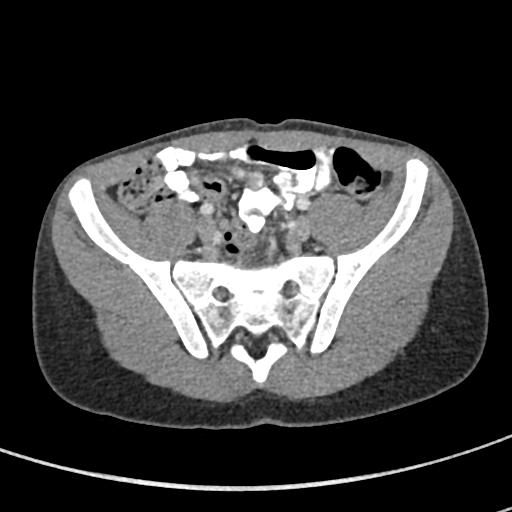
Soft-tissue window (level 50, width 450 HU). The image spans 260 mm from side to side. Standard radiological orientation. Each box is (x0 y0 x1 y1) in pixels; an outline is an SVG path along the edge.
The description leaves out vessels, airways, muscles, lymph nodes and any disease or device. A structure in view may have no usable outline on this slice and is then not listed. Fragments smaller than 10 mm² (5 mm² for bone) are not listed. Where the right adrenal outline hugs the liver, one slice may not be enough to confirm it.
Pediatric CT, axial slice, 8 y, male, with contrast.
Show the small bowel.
Outline M251 143L272 149L332 146V180L323 190L297 195L289 211L276 207L258 233L239 228L234 238L241 254L231 256L223 250V235L216 220H231L238 215V203L245 185L234 178L229 168L239 166L244 170L261 172L263 181L276 194L279 190L272 183V178L279 168L238 160H198L192 165V170L196 174L219 177L227 191L219 202L203 199L185 202L168 198L171 193L165 181L168 169L156 153L167 146L213 152Z.
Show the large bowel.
At (118 157 169 213); (237 230 257 246); (333 145 383 200).
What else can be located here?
- Bone: outline M81 179L89 181L102 217L127 247L146 259L170 263V280L191 311L206 346L205 357H196L187 349L163 306L129 265L108 253L88 235L69 199L70 190Z; outline M302 256H327L334 267L333 275L318 299L313 324L299 348L277 324L257 333L244 325H236L215 347L202 319L172 275L175 264L180 260L259 270Z with a hole M287 279L300 285V292L292 299L278 293Z with a hole M218 285L225 286L234 294L229 303H221L211 295Z; outline M271 344H281L286 348V351L270 366L267 375L262 382L256 381L253 377L251 368L245 362L235 358L231 352L232 348L235 345L241 346L255 362L265 356Z; outline M411 159H418L428 169L415 217L404 234L370 266L357 283L325 349L312 352L320 312L338 271L337 257L362 249L385 227L402 196L406 181V164Z
- Body surface (skin): outline M228 118L260 122L302 119L334 124L408 142L437 161L457 190L471 222L487 289L485 345L477 364L461 382L420 403L356 421L316 427L260 426L235 430L170 429L131 423L80 409L51 388L40 369L34 348L32 274L38 232L56 188L73 169L91 158L159 134Z